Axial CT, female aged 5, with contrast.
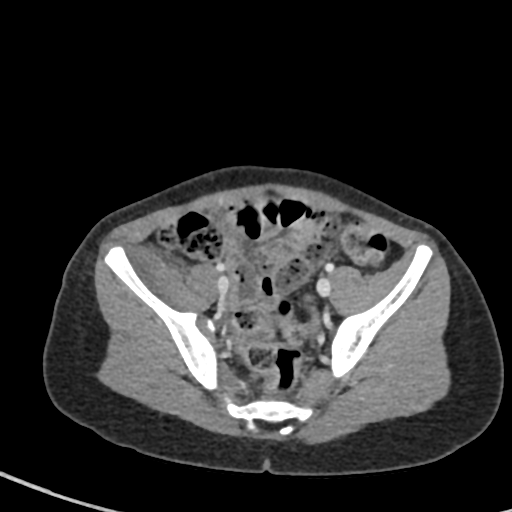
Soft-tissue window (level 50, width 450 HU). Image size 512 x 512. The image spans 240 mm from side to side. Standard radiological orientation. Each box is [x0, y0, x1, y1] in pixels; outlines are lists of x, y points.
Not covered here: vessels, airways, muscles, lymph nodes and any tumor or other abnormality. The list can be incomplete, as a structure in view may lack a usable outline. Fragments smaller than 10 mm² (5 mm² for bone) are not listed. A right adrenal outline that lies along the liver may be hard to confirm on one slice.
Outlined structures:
| Structure | Location |
|---|---|
| Large intestine | outline 190,208 203,212 221,228 224,237 224,248 217,262 213,263 200,259 193,260 177,250 168,249 156,242 156,231; outline 308,292 315,295 322,324 318,332 305,345 277,340 253,340 237,349 234,347 227,328 228,316 232,312 246,307 271,309 282,298 290,297 297,300; outline 354,218 363,220 388,238 390,244 389,251 385,259 380,264 376,266 358,265 354,263 342,249 341,232 |
| Small intestine | outline 259,194 291,196 350,217 339,231 337,253 325,261 304,285 283,295 270,307 246,305 227,312 224,301 230,283 223,262 226,233 205,210 |
| Rectum | outline 258,342 290,344 302,350 305,358 299,371 297,387 292,393 287,395 264,393 263,380 249,369 242,358 243,348 248,344 |
| Bones | outline 114,247 122,248 135,274 154,296 173,310 183,313 191,312 196,315 195,326 209,342 215,355 216,386 214,388 207,388 196,379 184,361 164,321 106,263 105,257; outline 258,401 286,402 297,408 309,409 311,413 304,420 301,420 296,416 287,417 281,420 269,420 254,417 251,419 251,423 253,426 251,428 248,425 249,422 245,418 235,417 230,414 227,409 227,405 229,403 241,407; [282, 428, 289, 433]; outline 420,245 427,246 432,253 415,287 380,326 354,365 343,375 335,376 331,363 332,343 340,325 349,316 364,312 381,301 403,277 |
| Skin surface | outline 234,165 293,167 332,176 426,222 448,240 479,285 495,325 503,359 504,382 499,405 478,436 431,465 398,473 332,479 234,475 146,458 107,442 58,409 44,382 43,352 64,272 82,240 100,220 128,204 193,176 |